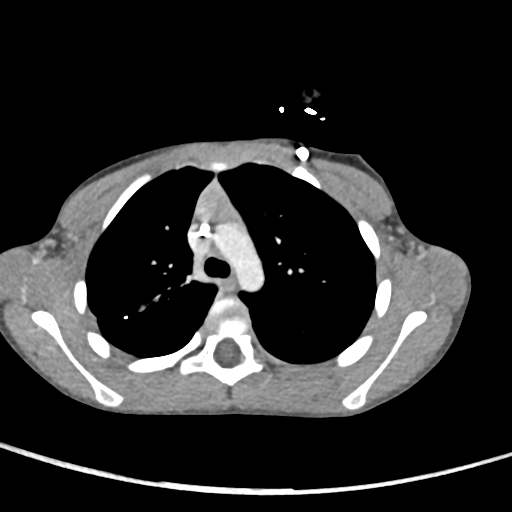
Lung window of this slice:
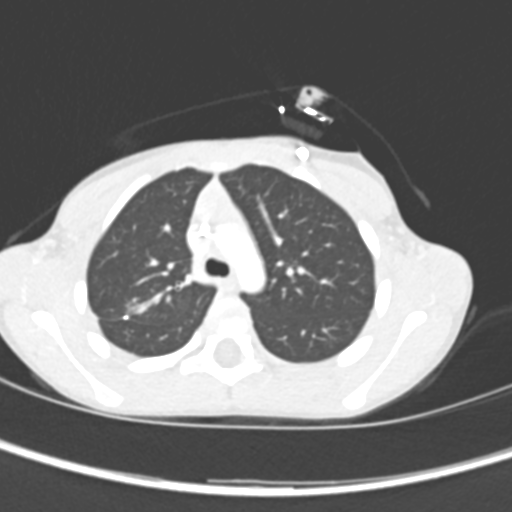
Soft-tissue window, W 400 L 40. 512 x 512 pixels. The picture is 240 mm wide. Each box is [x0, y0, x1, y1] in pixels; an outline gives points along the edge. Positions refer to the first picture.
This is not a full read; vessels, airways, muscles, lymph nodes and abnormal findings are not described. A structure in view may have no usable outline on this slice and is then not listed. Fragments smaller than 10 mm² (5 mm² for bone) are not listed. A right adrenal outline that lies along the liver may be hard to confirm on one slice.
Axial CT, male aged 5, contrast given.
Outlined structures:
- Spinal canal: [214, 338, 241, 367]
- Right lung: outline 184,168 207,172 210,179 197,194 185,231 185,242 191,253 190,270 175,286 181,289 196,282 212,286 215,293 186,343 162,355 137,355 115,345 103,333 88,301 88,263 100,239 141,188 169,172 with a hole 160,291 164,293 160,300 141,314 129,311 132,305 146,301
- Left lung: outline 246,164 276,168 324,194 353,221 371,255 375,288 373,305 355,338 330,357 319,361 288,361 270,352 254,328 250,308 241,294 260,292 266,284 266,269 250,227 238,207 238,170
- Thymus: [195, 178, 239, 221]
- Esophagus: [221, 278, 237, 291]
- Skeleton: outline 37,311 47,312 54,318 66,347 77,362 96,380 122,398 117,405 107,405 96,398 92,385 75,366 55,338 32,319 32,314; [74, 281, 85, 313]; [88, 332, 109, 357]; outline 144,176 148,176 149,178 133,192 112,219 104,227 103,224 106,216 119,197 136,180; outline 196,333 199,333 200,335 200,342 172,365 149,372 136,372 129,368 130,364 138,360 166,356 177,352 188,344; outline 235,319 243,321 245,324 246,327 242,332 250,337 249,342 253,351 252,357 256,363 261,365 261,369 249,373 231,385 219,380 206,371 192,371 183,374 180,370 182,362 198,355 204,348 208,337 218,333 222,322 with a hole 226,336 232,337 237,342 246,357 242,364 233,368 220,367 212,357 216,343; [211, 299, 234, 314]; [292, 166, 319, 187]; outline 365,336 371,337 371,342 364,354 353,363 346,366 341,366 338,362 339,356 356,341; outline 415,311 424,312 426,315 425,320 416,326 403,339 395,353 368,388 365,394 365,401 363,404 355,408 346,407 343,403 344,399 367,380 383,363 395,345 405,319 409,314; [359, 221, 379, 257]; [375, 280, 391, 316]
- Outer skin contour: outline 256,138 287,138 361,158 381,177 406,225 424,240 455,254 465,265 470,290 457,333 440,360 415,384 373,409 342,418 113,415 94,410 55,389 1,340 1,250 41,236 53,223 68,196 87,178 115,162 157,148 190,142